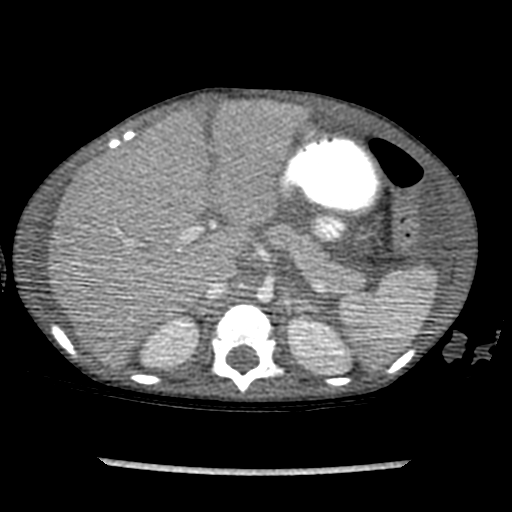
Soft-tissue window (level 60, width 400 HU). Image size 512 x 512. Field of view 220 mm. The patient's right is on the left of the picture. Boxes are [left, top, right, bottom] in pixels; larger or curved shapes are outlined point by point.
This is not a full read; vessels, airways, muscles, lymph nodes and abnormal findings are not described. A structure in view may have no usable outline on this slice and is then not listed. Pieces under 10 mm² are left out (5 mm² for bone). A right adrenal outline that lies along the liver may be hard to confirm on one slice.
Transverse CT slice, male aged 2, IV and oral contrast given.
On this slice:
Spinal canal: [227, 345, 259, 373]
Liver: outline 233,97 275,99 312,108 279,169 276,216 258,228 235,256 236,270 230,277 211,283 190,309 151,328 125,368 119,371 108,369 82,347 68,315 54,299 47,279 50,234 68,180 80,165 127,142 162,116 194,102
Spleen: outline 421,265 432,265 438,273 437,293 425,321 412,341 392,361 373,373 364,372 340,328 341,295 371,292 384,273
Stomach: outline 325,133 344,133 355,138 377,168 381,195 374,207 361,218 340,215 282,193 280,179 290,153 306,139
Pancreas: outline 282,223 289,225 298,234 305,233 314,238 331,253 338,263 363,272 367,277 366,287 363,290 332,292 323,285 308,281 300,273 289,253 284,249 273,247 266,237 265,230 268,226
Small intestine: [309, 211, 379, 249]
Large intestine: outline 371,134 383,136 400,146 417,158 425,168 418,234 415,247 408,256 398,255 391,248 391,191 364,142
Left adrenal gland: [292, 291, 323, 317]
Right kidney: [138, 315, 200, 370]
Left kidney: outline 297,316 323,320 337,330 354,358 354,362 347,372 341,375 322,375 305,370 295,362 286,342 285,332 288,322
Bones: [52, 326, 74, 353]; [132, 375, 158, 384]; outline 238,305 256,307 267,318 270,326 267,339 273,340 275,343 271,352 271,360 281,370 280,373 273,375 256,377 243,391 230,377 221,376 213,370 215,352 212,341 218,336 217,326 226,312 with a hole 243,343 250,345 260,359 259,364 244,375 225,362 228,351; [327, 378, 349, 385]; [388, 350, 413, 372]
Skin surface: outline 220,87 301,90 368,108 424,146 451,171 465,191 477,226 477,263 463,308 451,329 430,353 391,385 369,393 352,392 310,400 190,399 147,393 125,385 106,385 71,365 26,310 14,278 13,238 22,211 40,183 65,158 125,118 179,94